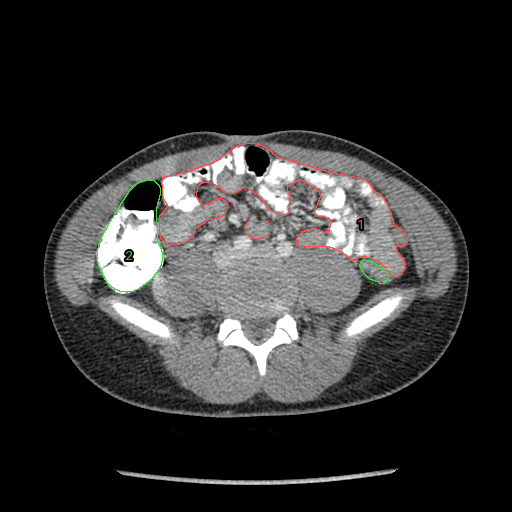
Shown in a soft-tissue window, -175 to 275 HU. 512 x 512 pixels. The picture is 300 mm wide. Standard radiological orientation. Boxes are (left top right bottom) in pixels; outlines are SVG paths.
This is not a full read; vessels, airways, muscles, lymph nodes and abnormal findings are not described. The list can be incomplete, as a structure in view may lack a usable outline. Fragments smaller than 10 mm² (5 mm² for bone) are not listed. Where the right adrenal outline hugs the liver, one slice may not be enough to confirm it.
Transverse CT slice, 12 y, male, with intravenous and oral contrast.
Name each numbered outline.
1: small intestine
2: large intestine
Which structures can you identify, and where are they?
Small intestine: outline M243 143L260 144L283 159L365 179L384 198L394 224L407 237L403 246L396 247L405 264L402 273L391 275L378 261L365 256L352 261L328 246H298L295 241L302 231L316 228L327 232L330 226L327 217L314 213L319 192L300 179L287 187L291 200L285 215L268 209L247 187L227 193L212 183L203 182L197 187L198 200L207 204L222 198L228 204L225 213L199 225L187 241L173 245L165 243L159 234V215L167 206L162 196V178L211 163Z; (245 221 269 239)
Large intestine: outline M147 179L154 180L160 187L156 221L162 261L154 276L141 287L133 291H119L104 279L97 262V248L104 230L128 191L136 183Z; outline M363 259L372 261L387 272V280L384 283H379L377 281L369 279L363 273L359 266L360 262Z
Skeleton: outline M116 303L125 304L160 322L167 328L169 334L167 336L157 335L132 323L123 317L116 310L114 307Z; outline M285 316H289L295 322L297 337L288 343L278 344L269 352L265 361V372L262 374L259 371L255 358L248 350L237 345H225L218 337L220 326L224 321L236 320L239 323L244 336L252 344L259 345L273 335L277 322Z; outline M392 298H397L399 301L388 315L358 333L350 334L348 332L349 327L355 319L383 300Z
Outer skin contour: outline M284 130L321 132L366 147L419 180L450 210L465 240L469 278L459 325L441 357L417 380L385 397L338 409L294 415L204 417L166 413L126 403L97 387L66 353L46 302L44 255L50 234L62 213L109 169L165 138L201 131L256 136Z